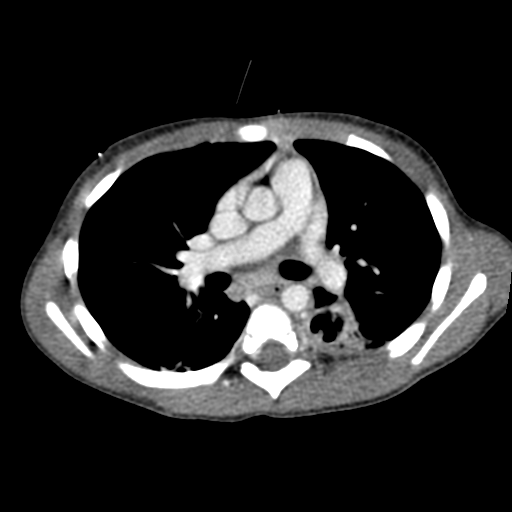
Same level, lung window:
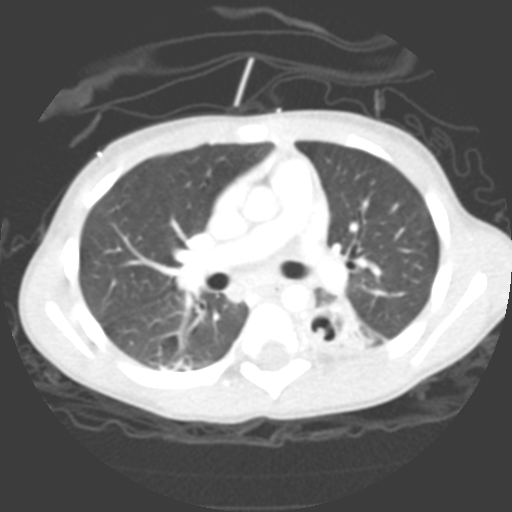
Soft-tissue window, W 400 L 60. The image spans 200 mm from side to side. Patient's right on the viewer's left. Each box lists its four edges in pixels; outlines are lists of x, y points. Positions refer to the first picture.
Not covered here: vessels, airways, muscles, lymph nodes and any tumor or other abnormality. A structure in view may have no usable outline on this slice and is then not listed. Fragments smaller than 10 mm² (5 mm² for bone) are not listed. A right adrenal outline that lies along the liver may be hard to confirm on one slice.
Axial CT, male, younger than 2 years, IV and oral contrast given.
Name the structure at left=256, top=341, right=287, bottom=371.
Spinal canal.
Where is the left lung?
Outline (298, 140) (335, 142) (364, 150) (389, 162) (419, 190) (433, 220) (439, 236) (440, 257) (429, 299) (401, 332) (379, 345) (364, 335) (345, 295) (348, 282) (346, 257) (340, 252) (339, 244) (330, 246) (326, 242) (329, 220) (326, 197) (313, 166) (294, 145); left=311, top=312, right=340, bottom=340.
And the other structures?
Right lung: outline (257, 142) (266, 143) (266, 156) (221, 193) (202, 231) (185, 237) (178, 225) (171, 222) (185, 243) (185, 248) (176, 249) (173, 253) (180, 265) (167, 267) (144, 261) (175, 277) (184, 294) (183, 314) (186, 316) (194, 306) (197, 313) (195, 324) (204, 315) (195, 301) (206, 288) (206, 279) (217, 272) (226, 274) (229, 282) (221, 291) (230, 302) (242, 302) (248, 310) (239, 334) (220, 359) (196, 369) (182, 359) (171, 366) (159, 364) (149, 367) (141, 363) (109, 339) (82, 295) (78, 270) (80, 234) (86, 216) (124, 173) (147, 158) (206, 143)
Esophagus: left=259, top=283, right=283, bottom=302
Skeleton: outline (49, 302) (52, 302) (56, 305) (76, 335) (90, 352) (90, 356) (80, 350) (48, 315) (46, 311) (46, 305); left=61, top=239, right=77, bottom=278; left=74, top=304, right=104, bottom=349; outline (118, 169) (120, 171) (111, 185) (95, 201) (89, 206) (87, 206) (84, 201) (86, 196) (101, 180); outline (229, 359) (231, 360) (213, 382) (185, 388) (160, 388) (146, 386) (132, 379) (119, 366) (121, 363) (126, 363) (132, 366) (158, 372) (163, 370) (186, 372) (201, 370); left=239, top=125, right=266, bottom=140; outline (298, 359) (308, 362) (309, 367) (286, 384) (275, 398) (273, 398) (267, 390) (247, 378) (241, 371) (242, 364) (245, 362) (254, 365) (260, 371) (273, 372) (285, 367) (291, 361); left=242, top=304, right=297, bottom=354; left=346, top=134, right=388, bottom=158; outline (421, 322) (424, 324) (424, 328) (417, 341) (403, 354) (391, 357) (390, 351) (387, 347) (390, 342) (414, 324); outline (478, 273) (483, 274) (486, 278) (486, 286) (484, 290) (470, 302) (438, 336) (421, 361) (417, 364) (412, 363) (412, 359) (419, 352) (437, 327) (459, 303) (467, 291) (471, 281); left=427, top=194, right=449, bottom=243; left=432, top=263, right=451, bottom=310
Outer skin contour: outline (297, 111) (350, 114) (406, 134) (431, 156) (455, 197) (468, 212) (510, 235) (511, 282) (507, 300) (510, 307) (477, 343) (408, 389) (371, 405) (302, 417) (237, 421) (176, 418) (134, 405) (78, 381) (38, 348) (22, 318) (24, 279) (68, 191) (95, 158) (132, 134) (171, 122)